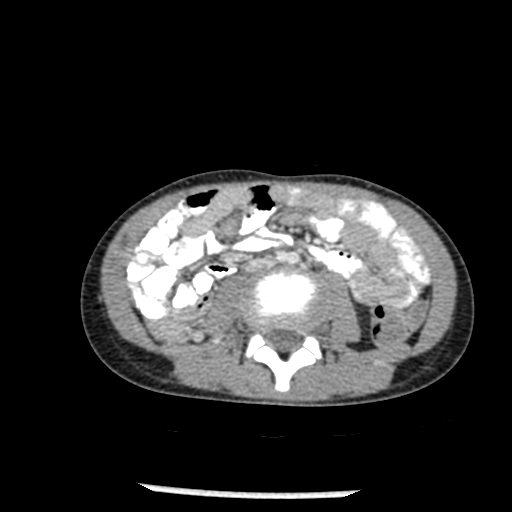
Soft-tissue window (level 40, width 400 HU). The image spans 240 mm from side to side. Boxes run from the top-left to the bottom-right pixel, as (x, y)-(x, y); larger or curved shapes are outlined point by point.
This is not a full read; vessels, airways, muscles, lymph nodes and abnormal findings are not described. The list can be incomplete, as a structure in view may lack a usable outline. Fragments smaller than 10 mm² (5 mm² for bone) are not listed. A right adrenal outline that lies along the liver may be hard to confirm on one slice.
Axial CT image, 7 y, female, with intravenous and oral contrast.
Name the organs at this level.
Small bowel and large bowel.
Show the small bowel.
Outline (248, 183) (282, 183) (335, 198) (380, 202) (394, 214) (421, 250) (431, 273) (429, 285) (404, 305) (377, 301) (362, 303) (355, 298) (341, 274) (303, 249) (283, 247) (259, 254) (220, 251) (215, 255) (218, 262) (238, 267) (234, 275) (220, 282) (212, 305) (205, 314) (189, 320) (141, 316) (130, 297) (125, 272) (133, 250) (146, 232) (188, 193) (213, 186); area 55.9 cm².
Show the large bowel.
At (146, 319)-(189, 339); (370, 295)-(429, 344); area 5.7 cm².
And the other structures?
- Bone: outline (257, 334) (261, 336) (264, 341) (264, 345) (271, 348) (283, 362) (287, 362) (292, 354) (303, 346) (307, 337) (312, 337) (317, 341) (320, 357) (312, 364) (305, 365) (297, 369) (289, 379) (289, 387) (287, 390) (277, 390) (275, 388) (276, 376) (271, 368) (267, 364) (257, 361) (252, 355) (249, 357) (246, 355) (250, 340); (256, 274)-(314, 315)
- Body surface (skin): outline (227, 169) (271, 175) (325, 173) (352, 176) (393, 190) (426, 211) (457, 248) (473, 292) (471, 335) (453, 367) (434, 382) (405, 395) (368, 403) (321, 407) (236, 403) (169, 395) (140, 387) (111, 370) (92, 348) (81, 316) (82, 281) (96, 245) (124, 211) (148, 194) (183, 178)